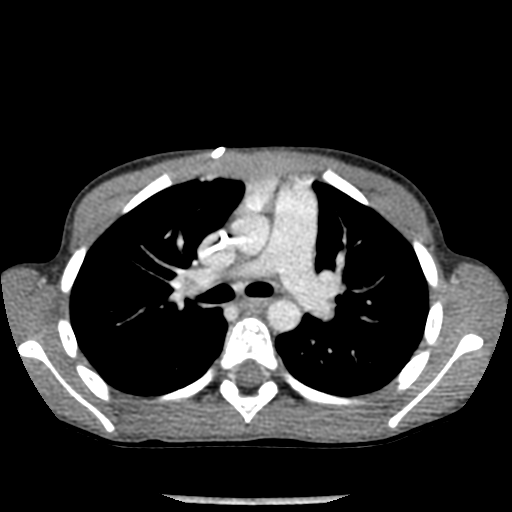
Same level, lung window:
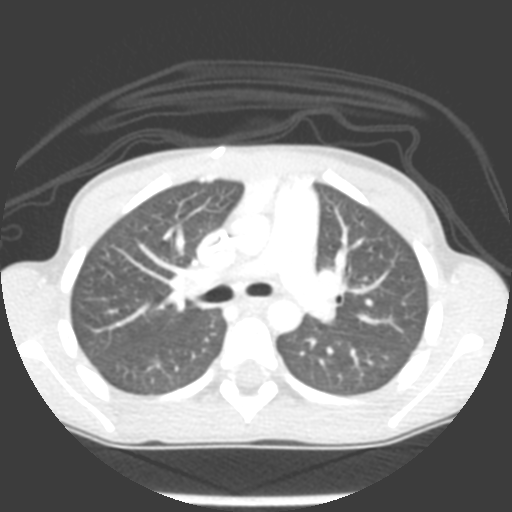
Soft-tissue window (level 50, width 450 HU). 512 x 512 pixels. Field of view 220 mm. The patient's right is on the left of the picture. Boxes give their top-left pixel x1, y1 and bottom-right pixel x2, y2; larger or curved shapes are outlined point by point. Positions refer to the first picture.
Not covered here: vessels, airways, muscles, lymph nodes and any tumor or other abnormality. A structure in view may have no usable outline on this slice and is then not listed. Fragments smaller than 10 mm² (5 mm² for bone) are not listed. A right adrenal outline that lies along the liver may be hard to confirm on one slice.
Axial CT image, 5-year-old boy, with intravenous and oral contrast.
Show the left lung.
Outline [316, 182, 331, 186, 370, 208, 395, 229, 411, 246, 427, 286, 427, 315, 417, 346, 387, 383, 366, 393, 336, 395, 311, 387, 288, 370, 276, 349, 276, 338, 295, 329, 306, 314, 329, 322, 336, 313, 337, 296, 347, 289, 344, 278, 347, 229, 343, 225, 343, 246, 335, 255, 333, 266, 316, 268, 319, 221, 319, 201, 314, 189].
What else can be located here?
- Right lung: outline [218, 178, 240, 182, 243, 194, 223, 224, 203, 237, 186, 267, 168, 263, 141, 247, 157, 264, 173, 273, 170, 279, 164, 280, 171, 288, 166, 300, 178, 310, 184, 308, 187, 300, 204, 309, 221, 310, 227, 324, 221, 350, 199, 377, 172, 391, 137, 395, 117, 389, 89, 361, 72, 327, 70, 296, 86, 254, 117, 220, 155, 194, 192, 180, 211, 182] with a hole [180, 230, 184, 236, 184, 247, 180, 252, 175, 246]; x1=199 y1=284 x2=233 y2=303
- Spinal canal: x1=236 y1=360 x2=262 y2=386
- Esophagus: x1=239 y1=299 x2=266 y2=316
- Bones: outline [28, 340, 33, 340, 40, 345, 47, 359, 60, 377, 76, 393, 93, 406, 111, 423, 113, 426, 113, 429, 111, 431, 108, 431, 99, 418, 67, 390, 53, 372, 41, 360, 33, 357, 27, 357, 21, 354, 19, 351, 19, 346]; x1=58 y1=321 x2=76 y2=356; x1=61 y1=249 x2=85 y2=291; x1=77 y1=365 x2=107 y2=399; outline [164, 174, 166, 174, 169, 177, 171, 182, 169, 185, 151, 194, 129, 210, 124, 210, 124, 207, 135, 195]; outline [208, 371, 211, 371, 211, 378, 201, 389, 187, 396, 172, 399, 165, 398, 166, 395, 182, 389, 197, 381]; outline [224, 380, 232, 382, 237, 388, 237, 394, 242, 398, 257, 396, 259, 393, 259, 389, 266, 382, 273, 382, 277, 390, 275, 394, 247, 422, 243, 416, 223, 396, 220, 391, 220, 386]; x1=221 y1=317 x2=277 y2=369; outline [288, 376, 290, 376, 294, 380, 308, 388, 341, 399, 344, 401, 344, 403, 328, 403, 310, 399, 292, 386, 288, 380]; outline [328, 170, 353, 186, 363, 195, 367, 203, 363, 203, 355, 199, 328, 182, 323, 177, 323, 174]; outline [471, 333, 475, 334, 482, 339, 482, 345, 476, 350, 467, 351, 463, 353, 453, 361, 439, 381, 401, 417, 394, 427, 391, 427, 388, 424, 390, 419, 401, 411, 434, 380, 453, 355, 460, 340, 465, 335]; outline [422, 352, 428, 353, 428, 358, 423, 369, 416, 379, 410, 384, 409, 387, 404, 389, 399, 387, 399, 377, 402, 370, 415, 356]; x1=414 y1=242 x2=437 y2=285; x1=425 y1=303 x2=442 y2=343
- Skin surface: outline [234, 146, 324, 147, 379, 162, 404, 176, 422, 193, 454, 249, 481, 262, 498, 277, 509, 297, 507, 310, 481, 376, 457, 409, 404, 433, 359, 443, 287, 440, 118, 442, 81, 430, 54, 412, 30, 376, 16, 345, 1, 305, 1, 274, 14, 266, 51, 255, 60, 242, 74, 200, 104, 172, 153, 154]